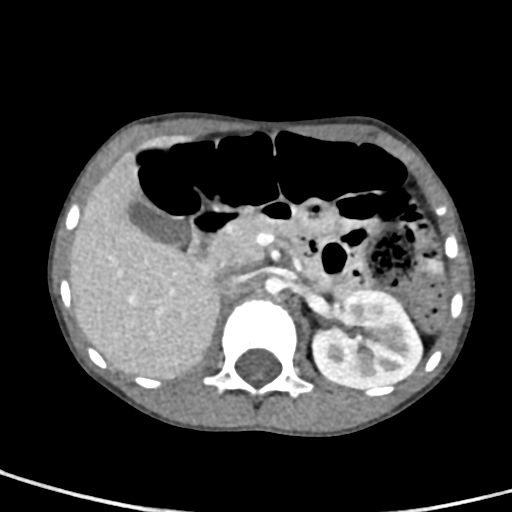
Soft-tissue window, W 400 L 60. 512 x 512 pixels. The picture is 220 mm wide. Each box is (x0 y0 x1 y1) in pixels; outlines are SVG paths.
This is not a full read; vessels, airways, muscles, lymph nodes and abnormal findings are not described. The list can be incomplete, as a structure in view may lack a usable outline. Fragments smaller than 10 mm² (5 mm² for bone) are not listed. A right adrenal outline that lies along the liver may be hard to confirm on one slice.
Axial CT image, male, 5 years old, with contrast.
On this slice:
Spinal canal at (237 351 279 385). Liver at outline M129 151L133 155L139 197L130 198L123 207L126 223L143 239L175 254L201 274L215 290L220 302L207 350L189 371L173 378H152L116 367L90 342L75 313L71 258L76 231L92 192L119 158Z; (139 135 191 147). Gallbladder: (124 199 193 246). Pancreas: (216 218 275 266). The duodenum is at outline M210 208L241 210L246 214L216 238L214 242V251L218 269L212 275H207L189 260L186 255V250L195 236L192 219L201 211Z. Small intestine: outline M372 192L379 197L377 225L365 243L363 260L372 287L351 290L339 300L328 291L309 285L304 266L291 241L278 235L276 226L269 219L247 214L248 210L262 208L276 200L298 208L314 199L331 204L345 196Z; outline M404 187H407L416 196L435 228L443 253L445 275L441 273L425 272L420 268L416 232L400 218V196Z. The large intestine is at outline M256 130H288L324 139L373 142L386 148L407 166V181L399 191V219L415 234L419 270L423 274L438 275L445 283L448 317L439 332L428 335L422 331L401 300L376 285L368 274V242L379 225L380 195L377 191L347 193L331 202L311 198L298 206L282 198L247 208L207 205L191 215L162 212L142 197L135 161L140 150L167 149L176 143Z. The left kidney is at outline M361 291H378L393 297L418 335L421 356L412 372L400 381L368 388L349 387L324 376L314 360L313 340L320 330L336 328L357 340L366 341L373 336L372 329L352 317L344 306L349 294Z. The skeleton is at (61 281 70 306); (66 205 79 229); (88 349 106 367); (136 377 159 387); outline M252 300L269 301L285 310L291 318L296 337L292 366L297 377L312 386L309 391L295 396L288 391L275 389L260 393L259 390L282 371L279 359L264 347L248 348L234 362L236 373L255 390L254 393L243 388H224L220 391L216 385L204 382L205 378L214 377L222 370L225 361L222 338L228 318L236 307Z; (366 386 393 395); (426 352 440 371); (436 207 445 214); (445 236 457 257); (451 294 462 317). Outer skin contour: outline M173 112L215 113L277 125L360 116L387 124L418 148L455 203L469 243L475 276V303L467 336L454 363L435 386L405 409L372 426L343 435L308 437L263 431H204L172 425L131 406L87 373L62 334L50 298L47 263L54 227L80 171L113 133L135 120Z.